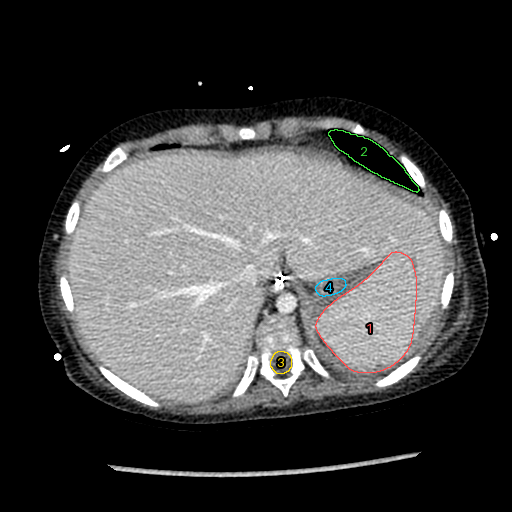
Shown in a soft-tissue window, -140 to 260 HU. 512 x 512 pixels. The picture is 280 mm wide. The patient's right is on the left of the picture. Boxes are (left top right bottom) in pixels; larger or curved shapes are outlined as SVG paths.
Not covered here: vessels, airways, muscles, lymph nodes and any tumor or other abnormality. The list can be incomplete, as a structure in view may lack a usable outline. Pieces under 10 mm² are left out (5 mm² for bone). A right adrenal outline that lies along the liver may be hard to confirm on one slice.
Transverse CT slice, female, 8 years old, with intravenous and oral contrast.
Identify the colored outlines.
1: spleen
2: left lung
3: vertebral canal
4: stomach
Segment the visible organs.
Liver: outline M174 153L216 157L264 153L300 156L365 178L424 208L439 232L444 267L437 301L423 330L415 333L417 269L408 252L393 249L365 265L309 281L297 277L281 256L269 272L255 307L241 371L224 391L201 403H173L158 399L127 381L97 355L84 334L70 282L69 255L86 206L104 179L132 162Z; area 171.8 cm²
Vertebral canal: (270 351 291 373)
Esophagus: (270 270 291 292); area 1.2 cm²
Spleen: outline M395 251L411 259L416 276L411 343L404 355L390 367L376 372L353 371L320 337L316 321L328 305L365 279Z; area 24.5 cm²
Stomach: (315 278 346 296); area 1.3 cm²
Left lung: outline M334 129L363 136L378 144L404 168L418 186L419 190L417 192L412 191L394 183L354 161L334 145L328 135V132Z; area 6.3 cm²
Bone: (60 278 73 310); (65 203 79 232); outline M102 368L110 371L120 379L142 392L156 405L151 406L145 404L117 388L102 373Z; (103 148 126 171); outline M250 356H253L257 359L253 377L246 389L241 394L235 395L234 393L244 376L248 358Z; (239 128 254 138); outline M290 346L293 349H297L299 351L303 369L300 371L294 382L289 387L287 395L285 396L278 387L274 385L260 372L262 367L261 357L267 351L269 353V366L274 373L272 377L274 379L281 380L287 379L293 374L291 372L293 362L289 350Z; (304 350 326 375); (355 126 360 131); outline M415 357L418 359L417 363L403 377L385 386L377 385L380 380L388 376L402 364Z; (402 157 424 186); (439 211 452 240); (441 274 453 306)
Body surface (skin): outline M316 96L356 100L398 118L437 152L464 189L483 238L488 296L485 325L467 362L440 383L376 405L301 417L212 425L168 423L134 415L115 409L78 387L67 375L44 323L38 293V270L48 219L60 191L84 153L116 126L150 112L182 108H239Z